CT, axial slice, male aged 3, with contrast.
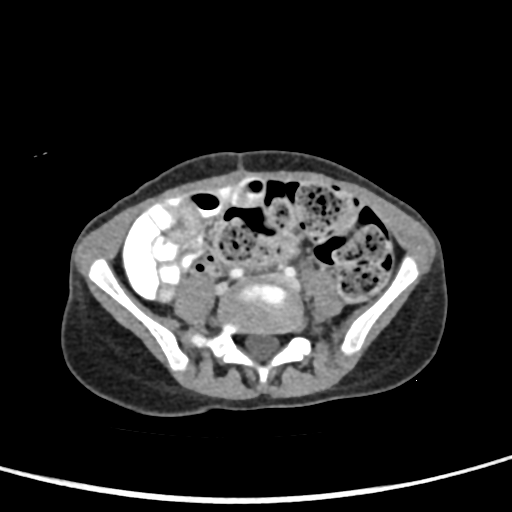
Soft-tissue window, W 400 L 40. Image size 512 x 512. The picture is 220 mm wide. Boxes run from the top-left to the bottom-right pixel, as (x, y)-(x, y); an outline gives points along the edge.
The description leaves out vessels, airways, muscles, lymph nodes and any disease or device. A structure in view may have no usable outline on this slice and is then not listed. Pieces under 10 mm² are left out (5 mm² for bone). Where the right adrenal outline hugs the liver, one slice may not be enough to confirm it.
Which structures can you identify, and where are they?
- Large intestine: outline (143, 212) (149, 215) (153, 223) (161, 231) (160, 235) (151, 245) (151, 254) (158, 272) (157, 293) (151, 301) (138, 294) (132, 288) (126, 276) (122, 260) (123, 245) (126, 236); (193, 253)-(223, 277); outline (270, 177) (335, 182) (365, 200) (378, 213) (391, 234) (394, 265) (387, 283) (376, 295) (357, 303) (346, 301) (336, 287) (337, 271) (315, 263) (312, 245) (306, 237) (297, 255) (283, 262) (238, 266) (220, 258) (214, 246) (220, 216) (230, 205) (259, 204) (264, 196) (266, 180)
- Small intestine: outline (248, 176) (264, 180) (261, 199) (255, 203) (227, 204) (206, 230) (204, 251) (189, 267) (172, 298) (167, 302) (157, 301) (160, 273) (152, 247) (163, 232) (148, 208) (178, 194) (229, 184)
- Bones: outline (100, 259) (105, 261) (117, 284) (132, 303) (145, 315) (163, 326) (173, 335) (178, 348) (187, 358) (184, 368) (173, 369) (160, 344) (144, 323) (90, 278) (89, 273) (92, 265) (95, 261); outline (227, 325) (230, 325) (235, 328) (235, 330) (229, 335) (236, 348) (251, 361) (250, 365) (236, 362) (226, 362) (224, 361) (222, 355) (217, 356) (213, 350) (205, 343) (199, 345) (193, 340) (195, 336) (198, 336) (206, 341) (212, 340) (218, 337) (224, 331) (224, 327); (260, 287)-(284, 303); outline (298, 337) (308, 341) (310, 349) (309, 352) (307, 354) (304, 354) (300, 360) (288, 361) (277, 365) (272, 365) (271, 363) (273, 359) (286, 348) (294, 338); outline (406, 258) (410, 258) (414, 262) (417, 270) (416, 277) (377, 317) (365, 335) (360, 347) (350, 353) (346, 353) (342, 349) (342, 345) (352, 324) (388, 290)
- Skin surface: outline (258, 150) (299, 152) (335, 162) (403, 201) (425, 220) (441, 249) (447, 294) (445, 324) (433, 356) (410, 379) (386, 391) (298, 407) (219, 410) (182, 417) (155, 417) (130, 411) (92, 392) (70, 370) (61, 345) (70, 259) (83, 229) (107, 208) (176, 164) (215, 152)